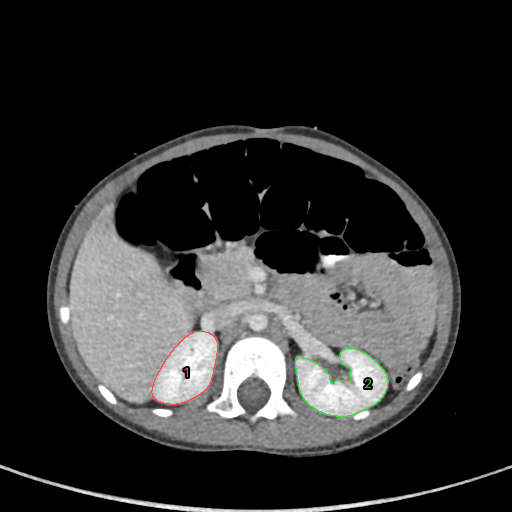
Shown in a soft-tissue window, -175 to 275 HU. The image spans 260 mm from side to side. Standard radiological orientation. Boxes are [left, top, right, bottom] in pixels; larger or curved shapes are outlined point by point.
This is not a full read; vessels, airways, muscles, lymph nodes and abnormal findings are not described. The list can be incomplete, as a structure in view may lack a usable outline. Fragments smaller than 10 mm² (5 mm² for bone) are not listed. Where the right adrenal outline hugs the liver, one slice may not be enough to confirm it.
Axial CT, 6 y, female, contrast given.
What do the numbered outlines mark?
1: right kidney
2: left kidney
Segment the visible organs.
Spinal canal: [237, 378, 269, 409]
Liver: outline 108,204 111,204 111,222 116,235 127,246 145,250 154,258 188,317 189,330 162,360 151,381 149,398 142,403 121,398 95,376 78,349 72,327 70,285 74,264 86,233
Pancreas: [201, 247, 255, 300]
Duodenum: [166, 251, 210, 316]
Small intestine: outline 286,230 338,237 357,256 428,249 436,265 436,309 432,333 422,350 388,368 366,349 330,345 315,336 302,324 297,312 272,297 273,278 252,249 252,241 258,234
Large intestine: outline 246,136 282,138 362,165 402,197 423,231 425,244 415,250 362,254 354,252 339,235 288,228 259,231 239,242 220,242 172,251 161,246 132,245 118,235 113,221 114,205 143,169 190,150; outline 413,358 419,359 418,366 402,386 397,389 394,389 391,386 391,371
Right kidney: outline 194,331 209,332 217,341 216,359 209,385 197,396 181,403 169,404 157,401 152,396 151,390 158,371 173,348 185,336
Left kidney: outline 346,348 360,350 374,359 387,376 387,388 379,401 357,413 347,416 329,415 310,406 302,397 298,387 295,358 300,356 317,363 327,371 331,382 337,379 348,381 350,369 339,360 340,352
Bones: [60, 308, 69, 321]; [100, 387, 114, 402]; [156, 410, 169, 416]; outline 247,338 268,340 281,351 285,365 285,381 281,396 290,410 288,413 279,413 272,418 258,414 270,398 271,390 267,383 256,374 249,375 237,387 237,400 243,410 240,414 234,417 224,417 209,409 209,406 222,393 224,371 230,350 237,342; [356, 412, 366, 418]; [408, 374, 420, 388]
Skin surface: outline 219,126 257,131 303,126 343,140 408,186 434,215 449,242 459,276 460,311 457,336 447,366 432,391 413,412 363,445 338,453 306,457 243,450 193,452 165,447 103,414 77,388 60,360 48,322 47,283 56,243 74,208 98,182 133,158 180,136